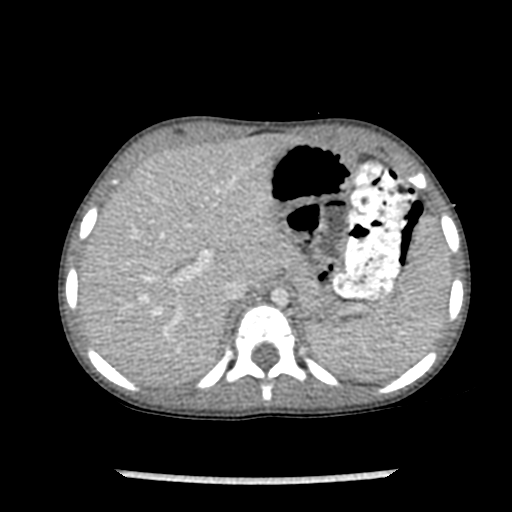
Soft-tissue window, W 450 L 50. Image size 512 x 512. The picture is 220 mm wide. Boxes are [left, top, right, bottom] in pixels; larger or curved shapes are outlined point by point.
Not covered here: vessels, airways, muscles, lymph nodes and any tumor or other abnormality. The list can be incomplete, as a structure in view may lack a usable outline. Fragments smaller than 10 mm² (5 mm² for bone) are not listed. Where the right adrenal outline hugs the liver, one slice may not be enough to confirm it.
Transverse CT slice, male under 2 years old, contrast-enhanced.
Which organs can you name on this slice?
Liver, vertebral canal, stomach, small bowel, pancreas, spleen and large bowel.
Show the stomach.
Outline 305,141 330,144 343,152 353,170 349,191 345,195 324,199 302,199 272,204 269,198 268,176 274,159 291,146.
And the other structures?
Liver: outline 268,133 305,138 276,155 267,173 276,276 255,283 234,302 220,334 215,361 206,371 178,385 141,387 133,384 90,341 78,304 82,252 104,205 124,178 151,154
Vertebral canal: [253, 342, 278, 368]
Small bowel: outline 340,197 346,198 342,249 339,265 330,280 334,298 329,300 321,292 302,254 287,241 277,244 273,209 299,201 313,202
Pancreas: outline 283,244 290,246 298,253 305,263 319,293 326,300 337,305 335,310 331,312 318,313 309,311 303,305 292,278 277,254 279,247
Spleen: outline 427,215 435,218 441,226 451,270 449,304 436,339 419,361 391,378 358,382 338,377 311,350 304,324 307,321 349,322 373,314 389,304 408,272 418,232
Large bowel: outline 360,152 392,165 427,201 405,273 394,292 376,303 342,300 332,288 332,280 343,262 348,196 354,181 356,156
Bone: [66, 269, 77, 308]; [80, 208, 97, 238]; outline 91,349 130,382 136,389 133,390 123,387 111,381 98,371 88,355 88,352; outline 227,349 231,352 231,356 227,361 221,376 214,384 203,388 199,387 198,384 200,381 223,358; outline 261,305 277,309 286,319 294,338 292,352 295,363 305,374 302,380 286,373 280,373 271,378 268,376 271,368 279,361 280,355 277,347 267,340 256,344 250,354 250,359 263,372 263,377 246,374 233,381 228,381 226,378 238,358 236,338 241,321 249,310; [262, 385, 271, 399]; [306, 359, 337, 384]; outline 432,352 435,354 435,358 432,364 419,377 400,388 388,392 380,391; [408, 173, 425, 188]; [441, 215, 458, 251]; [449, 279, 462, 319]
Body surface (skin): outline 188,116 268,121 359,120 394,134 422,159 459,218 470,270 469,304 461,334 446,362 427,383 390,406 364,413 311,418 204,420 157,415 128,407 86,372 69,345 59,310 58,275 68,229 98,175 128,140 154,124